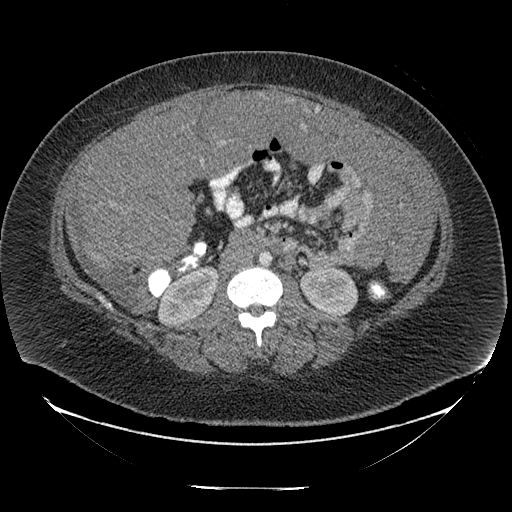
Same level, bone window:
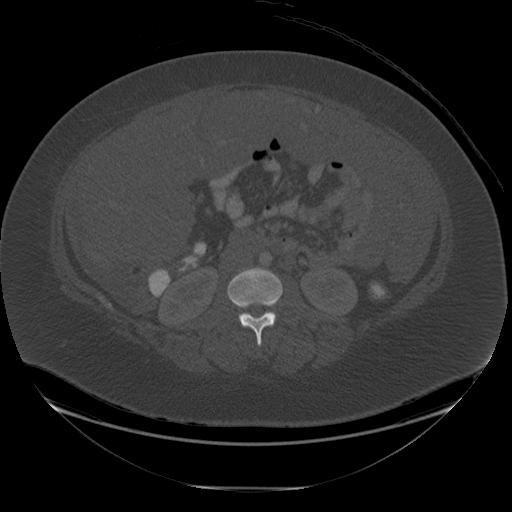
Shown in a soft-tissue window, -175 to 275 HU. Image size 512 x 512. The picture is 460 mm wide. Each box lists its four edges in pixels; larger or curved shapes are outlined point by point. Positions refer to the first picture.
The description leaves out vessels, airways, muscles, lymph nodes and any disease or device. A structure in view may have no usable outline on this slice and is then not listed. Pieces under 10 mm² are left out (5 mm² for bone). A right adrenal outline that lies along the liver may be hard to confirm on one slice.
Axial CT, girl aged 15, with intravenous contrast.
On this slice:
Spinal canal at outline (255, 303) (258, 303) (262, 306) (263, 312) (261, 315) (254, 316) (251, 313) (250, 307) (252, 304). Liver at outline (83, 242) (90, 243) (99, 248) (112, 267) (112, 269) (105, 270) (95, 265) (85, 255) (82, 248). Duodenum: outline (240, 227) (247, 227) (255, 235) (259, 237) (276, 238) (279, 240) (281, 244) (281, 252) (279, 254) (275, 254) (264, 246) (260, 247) (254, 245) (241, 245) (235, 247) (231, 245) (228, 240) (228, 236) (231, 231). Small intestine: outline (272, 135) (276, 135) (284, 146) (276, 156) (282, 166) (281, 179) (277, 186) (273, 186) (269, 171) (259, 165) (245, 169) (236, 182) (245, 210) (256, 216) (265, 201) (271, 199) (277, 204) (297, 193) (301, 193) (304, 205) (318, 204) (341, 180) (335, 173) (329, 174) (325, 170) (310, 184) (306, 179) (306, 169) (321, 160) (342, 160) (359, 175) (362, 187) (372, 190) (377, 198) (370, 225) (354, 244) (352, 263) (310, 268) (305, 253) (301, 251) (295, 256) (286, 253) (281, 240) (282, 236) (290, 235) (325, 252) (332, 250) (342, 236) (339, 229) (342, 211) (339, 207) (328, 218) (315, 223) (274, 216) (253, 226) (233, 225) (227, 213) (212, 208) (208, 179) (246, 160) (253, 149) (265, 146). The large intestine is at outline (198, 236) (206, 239) (207, 248) (203, 258) (197, 265) (172, 279) (157, 297) (153, 297) (150, 294) (147, 286) (146, 278) (148, 273) (167, 262) (185, 257) (192, 249) (194, 240); outline (373, 278) (377, 278) (383, 281) (392, 290) (394, 296) (390, 301) (377, 302) (369, 298) (367, 295) (366, 284). The right kidney is at outline (203, 266) (213, 267) (218, 274) (216, 288) (210, 303) (203, 311) (187, 321) (169, 327) (164, 325) (159, 321) (157, 314) (159, 303) (166, 289) (176, 279). The left kidney is at outline (331, 267) (338, 268) (347, 273) (357, 290) (356, 303) (350, 310) (341, 315) (330, 314) (313, 305) (306, 298) (301, 288) (301, 278) (307, 272). The bones are at outline (257, 267) (270, 271) (279, 279) (282, 285) (282, 293) (278, 300) (271, 306) (261, 303) (251, 303) (246, 307) (240, 307) (228, 296) (227, 289) (229, 282) (243, 269) (246, 270); outline (267, 311) (273, 312) (276, 315) (276, 318) (273, 325) (266, 326) (262, 329) (262, 342) (259, 345) (256, 342) (255, 332) (250, 327) (243, 326) (240, 323) (238, 316) (239, 314) (245, 312) (254, 317) (259, 317). Skin surface at outline (228, 50) (300, 52) (354, 66) (414, 97) (457, 141) (482, 180) (494, 208) (508, 294) (494, 349) (479, 373) (381, 413) (343, 423) (312, 427) (229, 427) (179, 423) (140, 415) (107, 403) (23, 359) (2, 296) (0, 239) (2, 218) (11, 193) (31, 155) (69, 110) (110, 82) (167, 60).